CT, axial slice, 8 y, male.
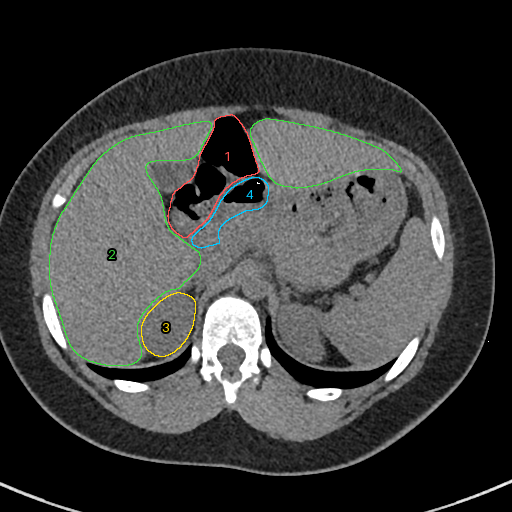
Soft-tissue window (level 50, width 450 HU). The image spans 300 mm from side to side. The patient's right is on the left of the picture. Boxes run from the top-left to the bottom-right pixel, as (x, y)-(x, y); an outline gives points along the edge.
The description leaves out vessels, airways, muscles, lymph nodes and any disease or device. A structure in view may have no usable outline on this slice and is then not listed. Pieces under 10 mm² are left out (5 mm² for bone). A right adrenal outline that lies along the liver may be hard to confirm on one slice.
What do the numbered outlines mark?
1: large intestine
2: liver
3: right kidney
4: duodenum
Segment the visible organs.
Liver: outline (200, 121) (209, 121) (211, 128) (194, 157) (151, 161) (145, 167) (161, 196) (169, 229) (199, 252) (199, 267) (179, 288) (163, 293) (142, 314) (137, 324) (141, 356) (136, 362) (105, 365) (89, 361) (70, 346) (50, 286) (50, 243) (58, 218) (92, 165) (109, 148) (131, 136); outline (265, 118) (323, 128) (369, 143) (385, 151) (401, 171) (359, 170) (307, 187) (277, 184) (268, 176) (250, 136) (252, 125)
Right lung: outline (187, 350) (189, 356) (180, 367) (162, 377) (158, 377) (156, 379) (148, 379) (146, 381) (133, 381) (131, 379) (117, 379) (105, 377) (94, 370) (93, 368) (96, 366) (100, 366) (102, 368) (116, 368) (118, 370) (139, 370) (142, 368) (151, 368) (153, 366) (159, 366) (161, 364) (171, 362) (180, 357)
Right kidney: outline (176, 292) (187, 294) (195, 301) (192, 328) (185, 341) (174, 352) (165, 356) (154, 355) (143, 344) (141, 336) (142, 322) (147, 313) (160, 300)
Gallbladder: (149, 162)-(183, 188)
Large intestine: outline (230, 114) (239, 120) (247, 132) (259, 171) (242, 177) (227, 187) (208, 218) (187, 237) (182, 237) (168, 222) (172, 194) (193, 176) (199, 155) (213, 129) (214, 120)
Right adrenal gland: (183, 280)-(205, 301)
Small intestine: (185, 160)-(196, 178)
Duodenum: outline (251, 177) (259, 177) (267, 183) (268, 195) (266, 203) (258, 209) (246, 210) (227, 220) (218, 231) (219, 243) (201, 248) (193, 245) (191, 241) (192, 236) (210, 219) (226, 192) (237, 183)
Spinal canal: (217, 344)-(245, 369)
Pancreas: outline (252, 212) (281, 215) (322, 238) (349, 266) (346, 277) (323, 289) (302, 289) (277, 276) (272, 257) (262, 244) (254, 241) (229, 244) (221, 238) (221, 231) (228, 222)
Left lung: outline (268, 326) (271, 330) (271, 335) (279, 348) (290, 358) (308, 368) (322, 370) (324, 372) (369, 372) (383, 366) (388, 367) (374, 379) (356, 387) (319, 387) (309, 383) (303, 383) (272, 354) (266, 342)
Stomach: outline (366, 171) (395, 174) (403, 186) (406, 211) (392, 239) (363, 260) (353, 262) (346, 259) (307, 224) (267, 209) (273, 185) (287, 190) (308, 190)
Left kidney: (276, 304)-(325, 362)
Left adrenal gland: (280, 284)-(302, 303)
Spleen: outline (410, 217) (416, 217) (423, 223) (431, 252) (429, 291) (423, 313) (412, 336) (397, 354) (378, 365) (358, 367) (329, 338) (324, 329) (323, 315) (355, 300) (374, 283) (398, 250) (404, 226)
Skeleton: outline (46, 295) (48, 295) (52, 301) (60, 325) (60, 329) (65, 340) (65, 347) (63, 347) (56, 341) (45, 322) (43, 314) (43, 302); (53, 194)-(65, 206); (115, 380)-(147, 392); (192, 346)-(199, 360); outline (226, 297) (247, 302) (254, 309) (259, 320) (261, 335) (256, 362) (259, 371) (253, 372) (240, 383) (235, 390) (235, 399) (231, 403) (226, 400) (223, 384) (214, 373) (210, 374) (211, 378) (208, 381) (200, 371) (203, 362) (202, 334) (206, 314) (212, 304) with a hole (230, 342) (239, 345) (245, 351) (245, 359) (239, 367) (242, 378) (232, 384) (220, 378) (222, 367) (216, 357) (218, 349); (260, 348)-(270, 366); (308, 388)-(341, 400); outline (415, 338) (417, 339) (417, 347) (413, 356) (399, 373) (391, 379) (387, 380) (386, 376) (388, 372) (400, 354) (408, 344); (431, 218)-(444, 257)
Outer skin contour: outline (243, 46) (299, 50) (335, 58) (381, 76) (413, 95) (438, 120) (457, 149) (479, 195) (491, 233) (495, 262) (493, 307) (485, 340) (468, 373) (438, 407) (397, 441) (367, 459) (332, 471) (266, 475) (227, 467) (159, 463) (112, 453) (85, 441) (51, 417) (29, 393) (1, 351) (0, 210) (1, 203) (27, 163) (80, 108) (123, 78) (177, 56)